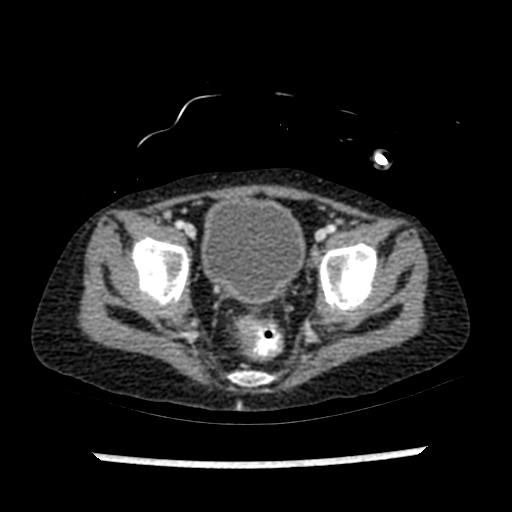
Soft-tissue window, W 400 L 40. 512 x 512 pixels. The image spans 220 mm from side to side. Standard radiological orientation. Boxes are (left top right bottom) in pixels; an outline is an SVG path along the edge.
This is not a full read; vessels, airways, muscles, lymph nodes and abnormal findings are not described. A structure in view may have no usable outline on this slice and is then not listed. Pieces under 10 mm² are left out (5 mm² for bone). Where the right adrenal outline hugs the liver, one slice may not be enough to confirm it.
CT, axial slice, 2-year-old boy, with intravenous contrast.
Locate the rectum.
At (235 316 284 360).
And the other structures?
Urinary bladder: outline M236 197L266 199L280 204L291 212L301 230L303 262L290 281L267 301H241L212 281L204 270L202 242L208 211L214 204Z
Bones: outline M147 237L179 246L185 252L188 260L187 275L183 289L176 300L172 297L163 304L140 288L139 273L134 263L133 252L136 244Z; (229 371 272 385); outline M360 243L370 247L375 252L376 263L370 283L371 289L367 296L352 308L341 309L335 303L332 306L326 301L322 287L320 267L323 258L331 250L355 246Z
Skin surface: outline M260 168H290L323 177L366 193L420 222L441 248L461 286L469 313V332L462 348L437 367L369 395L266 413L212 412L124 397L64 376L40 360L32 343L37 306L62 251L87 219L125 195L180 178L207 172Z